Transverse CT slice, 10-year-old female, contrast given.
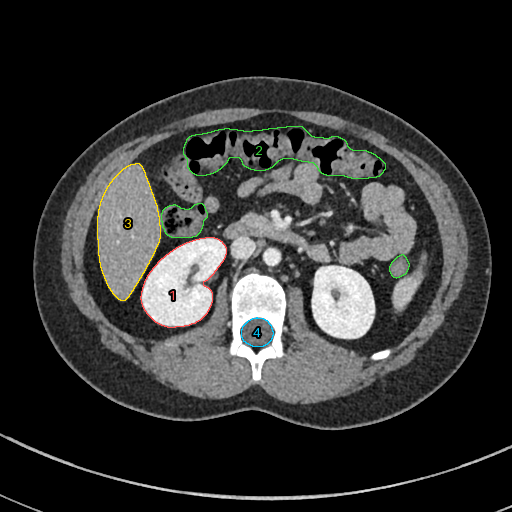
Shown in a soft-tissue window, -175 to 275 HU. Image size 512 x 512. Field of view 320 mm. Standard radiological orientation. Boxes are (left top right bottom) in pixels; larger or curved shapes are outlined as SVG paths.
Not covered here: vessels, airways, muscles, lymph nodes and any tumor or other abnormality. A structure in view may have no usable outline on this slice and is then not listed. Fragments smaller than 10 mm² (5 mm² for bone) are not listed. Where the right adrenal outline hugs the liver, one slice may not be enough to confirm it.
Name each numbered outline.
1: right kidney
2: large intestine
3: liver
4: spinal canal
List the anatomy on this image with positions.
| Structure | Location |
|---|---|
| Liver | outline M135 163L142 166L157 205L160 238L133 290L125 300H120L108 287L100 267L97 216L109 183L123 168Z |
| Right kidney | outline M205 237L217 238L226 247L223 261L203 282L212 292V302L207 313L195 323L184 326L167 327L155 322L144 310L140 299L147 275L161 258L176 247Z |
| Small intestine | outline M178 153H180L184 158L186 169L198 180L202 186L203 193L200 201L189 202L182 199L159 175V170L162 164Z; (205 195 219 214); outline M291 161L312 164L317 170V182L322 187V192L316 204L307 203L296 195L281 191L271 192L261 197L251 193L247 197L240 198L236 194L237 186L244 180L252 176H260Z; (306 242 331 262); outline M373 181L381 182L385 186L394 184L405 191L403 208L418 224L413 244L408 254L398 253L388 261L368 257L345 265L339 261L340 241L354 240L361 235L372 238L390 233L382 216L372 223L364 219L360 191L365 184Z |
| Large intestine | (161 203 207 237); outline M286 126H302L315 137L338 136L353 150L375 154L385 163V169L376 177L351 178L323 174L312 162L292 158H283L265 170H254L244 166L238 157H230L220 169L206 175H196L187 167L183 147L191 135L224 128L251 131Z; (389 254 409 278) |
| Duodenum | outline M237 220L245 226L251 228L268 231H278L282 229L291 230L303 238L308 243L309 248L306 250L303 247L292 243L281 242L267 237L255 235H240L233 239H228L224 237L222 233L225 228L230 223Z |
| Pancreas | outline M248 211H252L267 217L271 220L277 229L271 230L246 225L240 220V218Z |
| Spinal canal | (241 317 273 346) |
| Left kidney | outline M324 265L351 268L369 284L375 301V317L364 335L351 339L334 337L323 331L314 320L311 308L314 276L316 270Z |
| Spleen | outline M423 248L427 250L429 255L423 281L410 304L401 314H399L392 308L391 305L392 290L395 284L402 277L410 273L416 267L420 257V253Z |
| Bones | outline M249 274L267 276L275 280L281 287L285 300L280 335L282 355L267 358L264 361L258 380L252 377V366L249 360L230 352L234 338L232 294L236 284Z with a hole M253 317H263L275 330L272 344L257 354L241 342L239 333L240 327Z; (372 350 389 359) |
| Skin surface | outline M245 76L318 82L393 113L443 152L466 180L479 203L491 250L489 296L479 333L463 362L441 386L413 407L389 419L360 427L320 429L259 411H243L196 421L155 417L120 405L92 387L61 357L44 328L34 291V245L46 202L63 174L92 143L138 110L198 86Z |